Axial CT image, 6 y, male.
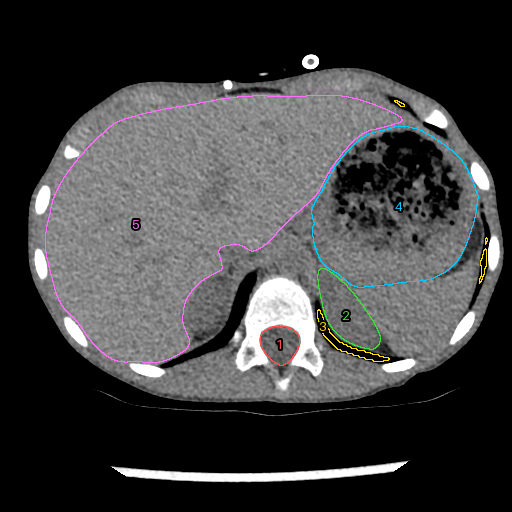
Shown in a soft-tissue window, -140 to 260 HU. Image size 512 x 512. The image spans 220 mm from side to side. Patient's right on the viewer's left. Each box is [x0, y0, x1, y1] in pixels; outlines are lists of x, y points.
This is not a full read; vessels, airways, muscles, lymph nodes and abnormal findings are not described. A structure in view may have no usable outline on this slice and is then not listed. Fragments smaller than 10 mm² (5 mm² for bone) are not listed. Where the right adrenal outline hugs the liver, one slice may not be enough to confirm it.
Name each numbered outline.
1: spinal canal
2: left kidney
3: left lung
4: stomach
5: liver
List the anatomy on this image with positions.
- Liver: outline 252,95 348,96 385,108 402,120 371,129 356,138 332,166 316,195 262,247 251,251 231,244 219,249 221,270 202,280 185,301 182,321 189,338 185,350 159,362 111,359 91,342 63,308 54,289 45,252 45,232 52,199 60,182 84,150 119,120 165,108; 96.6 cm²
- Right lung: outline 249,274 254,275 254,281 249,290 249,294 245,302 243,314 237,326 233,330 233,333 227,341 216,349 211,349 200,355 188,357 177,362 173,362 176,359 186,354 189,354 197,348 201,348 205,344 213,340 224,329 232,313 232,307 236,299 238,289 244,281 244,279; 2.1 cm²
- Right kidney: [185, 280, 224, 331]; 2.9 cm²
- Spinal canal: [260, 325, 299, 365]
- Pancreas: [295, 213, 311, 231]
- Stomach: outline 394,126 422,130 462,160 478,195 475,217 460,257 445,272 426,280 357,287 326,267 318,257 312,236 311,209 345,152 366,134; 38.4 cm²
- Left lung: outline 318,309 320,310 329,331 340,342 352,348 364,350 366,352 370,352 373,354 378,354 380,356 388,357 389,359 383,361 373,361 371,359 365,359 363,357 359,357 357,355 353,355 351,353 347,353 345,351 337,349 323,335 319,327 319,322 317,318; [479, 248, 486, 283]; 1.6 cm²
- Left kidney: outline 320,268 325,268 336,275 363,305 380,335 379,344 375,348 369,349 349,343 332,329 324,314 318,288 317,274; 5.3 cm²
- Spleen: outline 470,258 473,262 473,281 469,302 449,338 429,353 395,353 355,291 443,278 458,270; 11.9 cm²
- Bones: [34, 249, 47, 278]; [35, 185, 50, 213]; [64, 146, 78, 158]; [64, 317, 87, 346]; [130, 363, 164, 377]; [235, 332, 239, 340]; outline 277,277 298,285 309,299 314,323 313,342 322,362 317,375 307,368 292,364 300,345 300,335 291,326 283,324 268,326 260,332 259,344 267,358 266,363 255,364 244,370 237,366 237,354 246,337 245,318 250,301 264,282; [278, 378, 288, 389]; [382, 359, 415, 372]; [425, 110, 447, 127]; [450, 312, 474, 343]; [471, 162, 489, 189]; [488, 236, 498, 269]
- Skin surface: outline 328,66 369,70 430,98 449,115 487,167 495,192 499,263 481,320 465,344 436,367 374,395 339,403 305,405 218,405 174,401 137,389 83,357 66,340 48,312 34,283 28,259 28,212 32,195 72,125 107,96 142,82 283,80 315,74